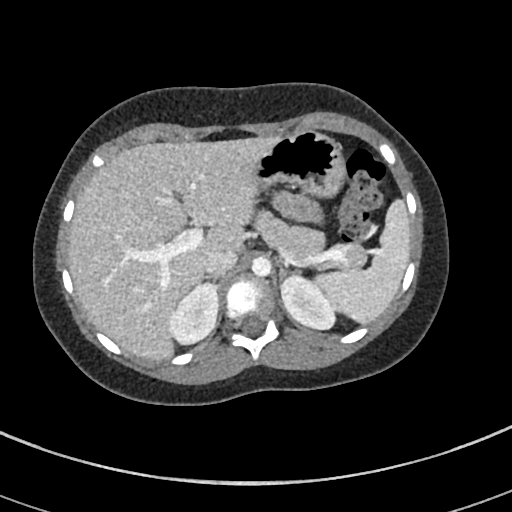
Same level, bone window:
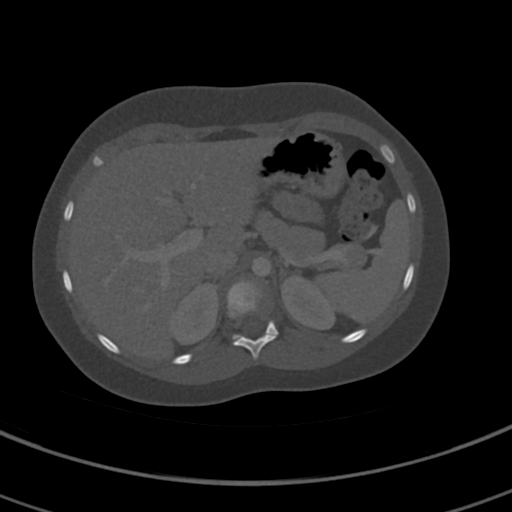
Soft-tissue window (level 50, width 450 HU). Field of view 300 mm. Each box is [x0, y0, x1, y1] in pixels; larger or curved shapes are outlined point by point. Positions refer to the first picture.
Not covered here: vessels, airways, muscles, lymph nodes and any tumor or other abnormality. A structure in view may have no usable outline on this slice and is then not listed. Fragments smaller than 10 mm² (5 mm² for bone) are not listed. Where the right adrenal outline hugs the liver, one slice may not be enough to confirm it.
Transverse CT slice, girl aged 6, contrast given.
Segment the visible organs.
| Structure | Location |
|---|---|
| Spinal canal | [238, 314, 264, 337] |
| Liver | outline 266,136 276,137 259,154 254,165 255,202 251,215 242,226 244,237 237,261 220,275 204,271 174,304 167,322 173,344 171,355 163,360 148,359 128,351 101,332 82,308 68,262 68,237 74,208 91,179 117,155 136,146; 99.9 cm² |
| Spleen | outline 397,198 404,201 408,217 407,267 384,311 374,321 363,324 337,311 314,277 325,272 365,270 378,249 388,207; 18.3 cm² |
| Stomach | outline 303,130 319,132 336,146 344,174 338,192 332,197 322,198 282,181 259,190 255,176 262,154 283,136; 15.3 cm² |
| Pancreas | outline 260,210 268,210 289,227 293,225 302,225 322,231 325,235 324,248 314,255 300,259 293,258 284,249 273,249 253,224 254,216; outline 350,242 358,243 364,248 367,254 367,259 362,266 353,269 341,269 332,267 323,270 316,270 310,267 312,264 320,264 329,260 338,261 344,266 349,267 350,263 346,257 346,248; 9.6 cm² |
| Small intestine | [270, 189, 325, 228]; 4.8 cm² |
| Large intestine | outline 358,146 369,149 383,160 388,167 388,172 377,188 383,195 383,202 379,209 370,214 372,222 367,234 360,242 343,242 337,234 337,220 340,203 348,188 344,162; 11.5 cm² |
| Right adrenal gland | [198, 275, 217, 283] |
| Left adrenal gland | [277, 264, 302, 283] |
| Right kidney | [170, 282, 218, 345]; 7.8 cm² |
| Left kidney | [281, 276, 336, 329]; 7.0 cm² |
| Bones | [62, 270, 72, 292]; [63, 201, 74, 220]; [93, 156, 103, 166]; [97, 333, 119, 353]; [172, 353, 191, 364]; [227, 282, 260, 316]; outline 271,320 278,333 271,341 266,343 261,348 256,358 253,357 252,353 247,348 240,345 236,346 233,344 234,340 232,337 235,334 244,336 252,340 256,340 261,337 265,333 268,322; [341, 329, 366, 343]; [380, 144, 394, 163]; [402, 264, 414, 289]; [406, 193, 416, 213] |
| Skin surface | outline 279,82 326,84 355,95 384,118 429,168 443,201 449,244 447,282 429,328 416,346 392,366 368,377 330,387 260,391 204,405 145,403 106,389 87,376 67,355 44,322 34,294 34,234 42,206 63,161 77,139 98,117 143,92 175,86 237,88 |